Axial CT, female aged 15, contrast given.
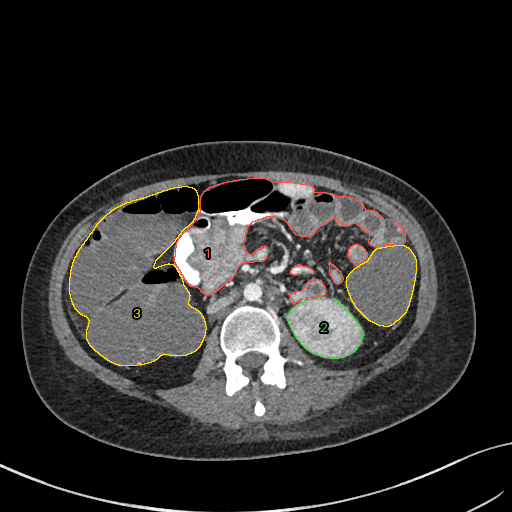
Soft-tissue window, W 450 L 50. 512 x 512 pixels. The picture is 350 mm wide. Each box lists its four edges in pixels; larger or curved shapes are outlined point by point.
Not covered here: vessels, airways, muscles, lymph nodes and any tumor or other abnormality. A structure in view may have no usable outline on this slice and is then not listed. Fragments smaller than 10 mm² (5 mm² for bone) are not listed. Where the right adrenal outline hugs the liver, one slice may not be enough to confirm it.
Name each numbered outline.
1: small intestine
2: left kidney
3: large intestine
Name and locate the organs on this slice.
Small intestine: outline (247, 178) (306, 184) (315, 192) (355, 198) (367, 211) (374, 210) (384, 219) (395, 220) (405, 234) (405, 241) (373, 246) (369, 244) (369, 234) (365, 230) (355, 223) (342, 224) (335, 218) (311, 235) (300, 236) (283, 219) (267, 216) (253, 221) (246, 228) (243, 241) (245, 250) (250, 254) (266, 246) (266, 258) (242, 263) (232, 278) (206, 295) (197, 287) (190, 286) (176, 266) (176, 242) (197, 217) (203, 191) (223, 182); left=290, top=264, right=313, bottom=275; outline (312, 279) (318, 279) (322, 282) (326, 290) (325, 294) (318, 297) (314, 296) (302, 299) (294, 304) (292, 302) (290, 294) (296, 291) (300, 291) (305, 286) (306, 283); left=328, top=262, right=343, bottom=284; left=347, top=244, right=367, bottom=265
Large intestine: outline (181, 186) (196, 190) (197, 213) (153, 266) (169, 263) (176, 267) (189, 292) (188, 303) (204, 318) (205, 335) (200, 346) (186, 355) (163, 354) (144, 364) (115, 364) (95, 351) (86, 339) (89, 321) (74, 308) (69, 294) (72, 262) (96, 224) (111, 210) (126, 202); outline (393, 245) (404, 245) (411, 250) (416, 259) (416, 273) (406, 312) (393, 324) (383, 326) (368, 320) (355, 307) (346, 287) (346, 277) (354, 268) (365, 262) (376, 248)
Left kidney: outline (316, 298) (337, 300) (361, 327) (363, 332) (361, 341) (357, 348) (348, 355) (338, 358) (317, 355) (306, 349) (294, 335) (286, 316) (297, 304)
Skeleton: outline (242, 306) (259, 308) (275, 319) (280, 335) (277, 349) (285, 360) (283, 363) (284, 387) (280, 388) (275, 384) (262, 381) (264, 364) (269, 356) (251, 349) (234, 360) (248, 382) (231, 395) (227, 394) (224, 370) (226, 354) (220, 343) (222, 326) (226, 318); left=254, top=402, right=264, bottom=415
Outer skin contour: outline (222, 140) (289, 142) (349, 156) (403, 180) (437, 210) (463, 257) (475, 307) (475, 340) (471, 356) (460, 378) (438, 401) (400, 423) (347, 443) (303, 453) (229, 461) (171, 459) (121, 449) (70, 427) (44, 404) (26, 366) (20, 312) (30, 261) (51, 222) (80, 193) (127, 164) (171, 148)